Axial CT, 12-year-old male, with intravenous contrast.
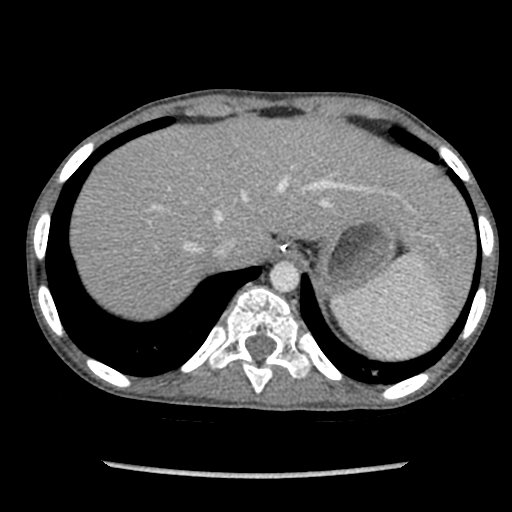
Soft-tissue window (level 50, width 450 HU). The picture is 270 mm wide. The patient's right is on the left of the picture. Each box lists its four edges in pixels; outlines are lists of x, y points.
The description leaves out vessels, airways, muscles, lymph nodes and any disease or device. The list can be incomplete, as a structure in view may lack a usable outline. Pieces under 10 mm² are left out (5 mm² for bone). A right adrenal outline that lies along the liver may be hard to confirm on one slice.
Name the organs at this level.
Vertebral canal, right lung, left lung, esophagus, liver, spleen and stomach.
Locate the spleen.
Outline (409, 252) (421, 255) (437, 278) (446, 308) (446, 330) (434, 346) (420, 355) (403, 360) (382, 360) (359, 347) (343, 332) (331, 310) (330, 299) (362, 286) (396, 258).
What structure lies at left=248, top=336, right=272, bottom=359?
Vertebral canal.
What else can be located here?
Right lung: outline (160, 118) (171, 122) (132, 137) (102, 155) (91, 166) (75, 196) (67, 224) (67, 247) (81, 287) (108, 316) (128, 324) (151, 324) (175, 312) (207, 278) (253, 266) (260, 273) (232, 293) (203, 342) (180, 365) (154, 375) (131, 375) (85, 353) (72, 340) (62, 324) (50, 290) (46, 249) (52, 215) (70, 177) (103, 144)
Left lung: outline (476, 271) (478, 272) (476, 287) (470, 298) (465, 322) (455, 340) (434, 363) (418, 373) (392, 383) (361, 381) (342, 372) (320, 348) (300, 309) (302, 279) (306, 276) (323, 321) (329, 331) (345, 347) (371, 362) (385, 364) (408, 362) (431, 352) (452, 329) (469, 300) with a hole (366, 364) (379, 369) (380, 376) (378, 378) (372, 376); outline (392, 129) (402, 130) (426, 144) (437, 153) (436, 161) (431, 161) (403, 145) (391, 133); outline (452, 175) (455, 176) (461, 183) (466, 193) (468, 201) (453, 181) (451, 177)
Esophagus: left=270, top=238, right=296, bottom=258
Liver: outline (295, 115) (335, 118) (357, 126) (425, 160) (453, 184) (473, 223) (476, 253) (467, 293) (452, 323) (448, 322) (444, 291) (430, 262) (421, 251) (403, 247) (396, 229) (388, 220) (373, 215) (352, 219) (322, 239) (273, 234) (260, 260) (207, 274) (171, 308) (152, 318) (119, 316) (93, 298) (74, 258) (70, 226) (80, 191) (90, 172) (102, 159) (142, 136) (172, 126) (248, 116)
Stomach: outline (365, 218) (381, 220) (391, 228) (395, 246) (389, 261) (376, 275) (362, 283) (340, 291) (327, 291) (316, 271) (316, 262) (322, 247) (340, 228)
Bone: left=34, top=214, right=49, bottom=258; outline (42, 286) (46, 288) (49, 292) (55, 307) (61, 327) (60, 334) (56, 333) (52, 329) (40, 307) (38, 292); outline (89, 143) (92, 144) (92, 149) (90, 153) (66, 179) (61, 181) (60, 174) (66, 163) (77, 151); outline (88, 360) (99, 362) (115, 370) (124, 376) (129, 383) (126, 386) (118, 386) (105, 380) (92, 371) (87, 364); outline (256, 288) (271, 292) (287, 304) (288, 315) (297, 325) (295, 349) (310, 364) (305, 376) (299, 379) (293, 377) (284, 366) (268, 364) (266, 360) (276, 349) (276, 341) (270, 336) (253, 335) (249, 335) (244, 341) (250, 361) (237, 358) (217, 367) (212, 366) (208, 356) (194, 369) (184, 371) (182, 367) (215, 327) (222, 328) (225, 338) (228, 338) (228, 318) (237, 305) (238, 298); outline (244, 364) (253, 366) (258, 369) (268, 368) (271, 371) (271, 376) (263, 385) (259, 392) (255, 390) (252, 382) (246, 374); outline (308, 333) (321, 352) (339, 372) (341, 376) (339, 379) (331, 379) (321, 372) (312, 361) (310, 355) (300, 346) (300, 339) (305, 334); outline (420, 374) (425, 374) (427, 376) (427, 379) (417, 389) (404, 396) (397, 398) (392, 399) (384, 396) (383, 394) (388, 388); outline (442, 147) (448, 149) (454, 154) (462, 164) (467, 172) (468, 178) (466, 180) (462, 179) (444, 159) (441, 154); outline (480, 289) (483, 289) (485, 292) (485, 304) (475, 327) (466, 337) (464, 337) (464, 329) (472, 304) (477, 292); left=479, top=216, right=493, bottom=255
Body surface (skin): outline (219, 88) (341, 91) (374, 96) (413, 115) (461, 157) (494, 221) (497, 234) (495, 287) (487, 319) (473, 346) (457, 369) (431, 393) (401, 407) (344, 412) (274, 412) (175, 405) (131, 399) (104, 391) (76, 373) (51, 346) (32, 306) (26, 255) (28, 225) (42, 191) (81, 143) (114, 122) (164, 98)